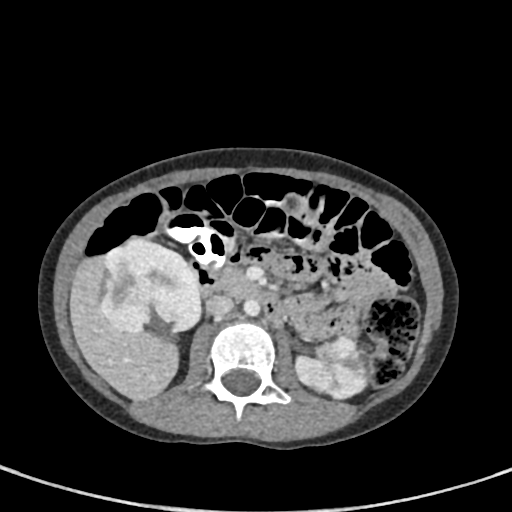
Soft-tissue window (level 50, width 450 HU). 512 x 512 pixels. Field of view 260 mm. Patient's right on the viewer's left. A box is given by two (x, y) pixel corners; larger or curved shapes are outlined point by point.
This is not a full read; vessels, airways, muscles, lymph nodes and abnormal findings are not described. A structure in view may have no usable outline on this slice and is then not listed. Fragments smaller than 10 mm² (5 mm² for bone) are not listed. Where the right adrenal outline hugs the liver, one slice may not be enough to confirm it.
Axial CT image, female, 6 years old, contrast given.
Anatomy:
Spinal canal at (220, 368)-(260, 397). Liver at outline (102, 255) (104, 273) (99, 309) (104, 317) (120, 332) (146, 332) (172, 343) (177, 349) (178, 364) (170, 382) (148, 399) (128, 397) (112, 387) (89, 364) (76, 339) (70, 314) (70, 294) (76, 270) (83, 260). Pancreas: (221, 267)-(255, 296). Duodenum at outline (191, 257) (211, 271) (220, 273) (219, 286) (221, 290) (212, 293) (204, 300) (201, 299) (198, 283) (190, 265) (189, 258); (253, 289)-(271, 305). Small intestine: outline (247, 171) (286, 174) (357, 194) (373, 205) (405, 242) (413, 261) (413, 282) (404, 292) (377, 294) (369, 300) (361, 315) (358, 338) (340, 335) (316, 344) (300, 339) (287, 324) (273, 327) (263, 313) (263, 308) (272, 300) (272, 292) (296, 294) (306, 289) (307, 283) (290, 282) (253, 264) (228, 265) (220, 271) (213, 270) (164, 231) (168, 217) (185, 206) (186, 185). The large intestine is at outline (164, 184) (174, 184) (183, 189) (183, 207) (167, 217) (163, 227) (155, 236) (151, 238) (131, 236) (125, 243) (105, 253) (89, 257) (82, 256) (87, 236) (114, 206) (134, 194); (284, 194)-(301, 212); outline (387, 294) (404, 294) (413, 298) (421, 311) (421, 324) (415, 346) (400, 378) (391, 385) (373, 389) (369, 384) (367, 365) (376, 345) (362, 328) (362, 316) (373, 298). Right kidney at outline (131, 238) (154, 242) (185, 260) (199, 291) (200, 315) (195, 323) (187, 325) (177, 321) (154, 300) (147, 305) (150, 319) (142, 325) (143, 331) (122, 331) (105, 316) (100, 304) (107, 291) (106, 278) (110, 273) (104, 259) (109, 251) (123, 246). Left kidney: outline (343, 336) (351, 338) (354, 343) (357, 356) (365, 370) (366, 385) (362, 390) (347, 398) (335, 399) (331, 394) (317, 391) (303, 383) (296, 375) (295, 359) (297, 356) (303, 355) (322, 360) (324, 354) (321, 345). The bones are at outline (242, 323) (258, 326) (269, 336) (274, 355) (270, 371) (271, 381) (289, 396) (290, 400) (287, 403) (248, 402) (243, 406) (238, 418) (231, 401) (218, 399) (214, 392) (205, 387) (215, 376) (211, 354) (216, 337) (227, 327) with a hole (235, 367) (252, 369) (261, 378) (260, 386) (251, 395) (235, 396) (221, 384) (220, 376). Skin surface at outline (251, 147) (296, 149) (337, 158) (387, 180) (420, 205) (443, 237) (457, 277) (457, 317) (447, 354) (428, 387) (405, 411) (371, 431) (337, 443) (275, 449) (246, 443) (164, 442) (131, 433) (88, 406) (69, 386) (52, 360) (38, 314) (38, 280) (44, 254) (68, 215) (114, 180) (181, 154) (215, 148).